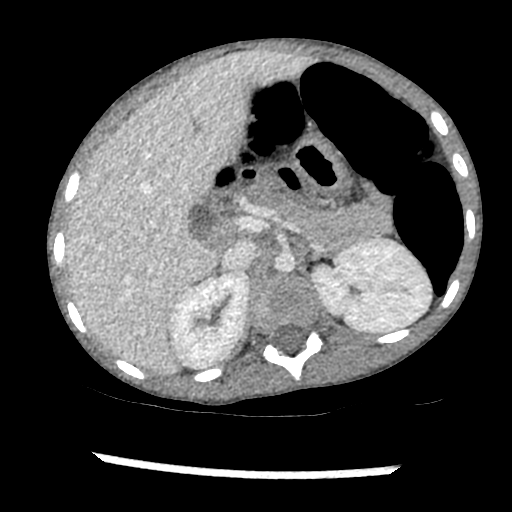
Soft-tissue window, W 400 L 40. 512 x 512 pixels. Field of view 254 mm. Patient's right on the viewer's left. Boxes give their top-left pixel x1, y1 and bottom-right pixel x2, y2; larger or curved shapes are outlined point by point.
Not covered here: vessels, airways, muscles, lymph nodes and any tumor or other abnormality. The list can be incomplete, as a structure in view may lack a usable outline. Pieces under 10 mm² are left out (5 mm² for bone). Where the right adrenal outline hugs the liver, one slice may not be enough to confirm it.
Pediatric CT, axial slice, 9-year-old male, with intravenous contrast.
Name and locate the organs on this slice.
Liver: outline [243, 50, 303, 54, 313, 56, 315, 60, 291, 76, 250, 89, 241, 144, 188, 206, 184, 215, 186, 233, 203, 248, 216, 251, 220, 265, 184, 287, 171, 302, 165, 323, 166, 341, 171, 356, 181, 369, 168, 376, 155, 374, 124, 361, 105, 348, 80, 314, 70, 285, 66, 257, 70, 211, 89, 160, 115, 127, 181, 75, 214, 58]. Right kidney at outline [230, 271, 244, 271, 249, 276, 248, 311, 242, 333, 221, 361, 205, 369, 188, 369, 179, 363, 172, 349, 169, 329, 172, 305, 189, 287]. Gallbladder: outline [198, 200, 203, 201, 207, 205, 210, 214, 211, 225, 205, 234, 201, 236, 193, 236, 189, 233, 186, 226, 186, 215, 191, 205]. Duodenum: outline [247, 166, 260, 167, 259, 181, 257, 186, 249, 188, 241, 195, 232, 214, 231, 220, 236, 232, 235, 239, 231, 244, 222, 249, 208, 249, 204, 247, 198, 239, 205, 236, 212, 229, 213, 219, 211, 207, 238, 180, 239, 170]. The large intestine is at outline [320, 60, 337, 62, 377, 81, 420, 112, 435, 132, 459, 192, 465, 220, 463, 252, 442, 297, 434, 294, 430, 277, 422, 264, 395, 237, 392, 199, 349, 169, 337, 153, 316, 135, 302, 136, 280, 159, 240, 166, 235, 181, 219, 196, 211, 203, 204, 199, 203, 194, 214, 175, 244, 143, 252, 89, 290, 78]. Pancreas: outline [254, 188, 277, 192, 314, 210, 333, 210, 368, 203, 389, 216, 392, 224, 391, 233, 387, 236, 361, 237, 344, 245, 328, 247, 271, 208, 249, 201, 245, 194]. Stomach: outline [306, 136, 323, 142, 340, 160, 352, 182, 351, 190, 346, 196, 324, 205, 314, 206, 262, 186, 260, 183, 262, 165, 283, 160]. The spinal canal is at outline [282, 324, 293, 324, 303, 330, 303, 344, 293, 352, 281, 351, 276, 348, 271, 341, 273, 331]. Left kidney: outline [377, 238, 389, 238, 407, 249, 426, 273, 432, 299, 424, 314, 407, 327, 363, 333, 351, 329, 338, 315, 325, 309, 314, 287, 311, 270, 318, 264, 333, 266, 334, 256, 340, 251]. Small intestine: outline [360, 178, 370, 183, 379, 193, 384, 196, 387, 196, 390, 199, 391, 215, 371, 201, 360, 184]. Skeleton: x1=53 y1=233 x2=64 y2=263; x1=65 y1=173 x2=79 y2=201; x1=67 y1=302 x2=85 y2=331; x1=116 y1=360 x2=143 y2=378; x1=195 y1=368 x2=220 y2=382; outline [312, 333, 315, 333, 322, 343, 320, 348, 315, 353, 312, 354, 301, 366, 301, 371, 298, 379, 283, 366, 267, 360, 263, 354, 266, 346, 270, 345, 277, 350, 279, 355, 294, 358, 307, 347, 306, 342]; x1=378 y1=330 x2=408 y2=342; x1=431 y1=112 x2=447 y2=134; x1=442 y1=280 x2=459 y2=307; x1=453 y1=154 x2=467 y2=176; x1=466 y1=210 x2=475 y2=237. The outer skin contour is at outline [260, 38, 304, 38, 356, 50, 413, 82, 444, 110, 467, 148, 479, 187, 481, 231, 473, 275, 458, 308, 432, 338, 407, 357, 372, 375, 228, 405, 197, 405, 155, 397, 105, 370, 82, 347, 66, 323, 56, 301, 48, 269, 47, 231, 54, 197, 71, 158, 86, 134, 130, 87, 161, 67, 194, 52].